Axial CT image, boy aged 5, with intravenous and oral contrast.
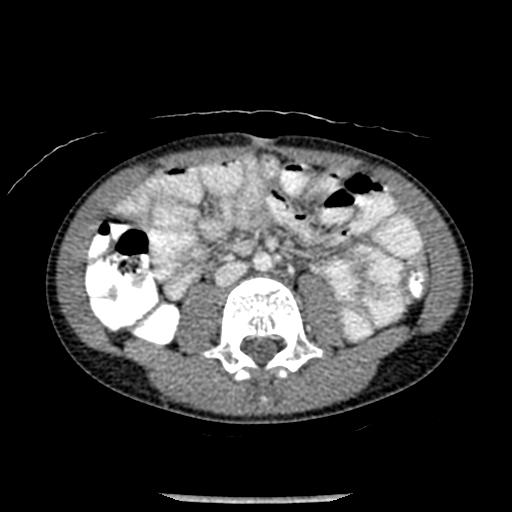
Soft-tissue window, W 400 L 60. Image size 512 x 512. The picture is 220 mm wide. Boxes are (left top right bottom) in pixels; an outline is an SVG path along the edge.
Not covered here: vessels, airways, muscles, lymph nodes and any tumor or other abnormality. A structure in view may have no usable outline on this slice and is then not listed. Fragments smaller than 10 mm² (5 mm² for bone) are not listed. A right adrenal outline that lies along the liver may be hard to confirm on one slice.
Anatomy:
[{"structure": "small bowel", "location": ["outline M250 152L274 154L282 163L297 161L361 170L390 189L417 226L425 253L424 260L411 263L403 272L401 289L407 307L400 320L378 329L362 341L348 343L334 294L316 268L326 248L306 246L273 229L257 233L253 250L248 255L214 247L207 257L202 277L180 298L172 300L164 294L152 268L149 228L135 218L113 212L112 208L162 166H193Z"]},
{"structure": "large bowel", "location": ["outline M106 215L135 222L147 232L148 261L156 292L179 310L177 327L169 344L149 341L129 332L110 331L90 308L85 289L86 256L90 240Z", "outline M426 262L429 265V290L423 300L418 302H412L408 298L404 290V277L409 269Z"]},
{"structure": "bone", "location": ["outline M255 279L276 281L289 290L296 303L306 340L322 353L320 357L309 358L294 371L284 366L268 367L275 355L287 347L285 338L274 333L246 335L239 349L254 364L243 366L241 368L249 375L237 379V373L228 371L218 357H207L204 353L221 342L223 311L232 291Z"]},
{"structure": "body surface (skin)", "location": ["outline M213 131L257 135L308 134L331 138L394 162L431 191L455 222L466 245L472 269L471 302L464 325L450 351L431 372L393 395L350 411L293 423L245 426L195 419L134 400L98 382L75 362L54 329L46 300L48 257L62 221L82 193L117 164L166 142Z"]}]